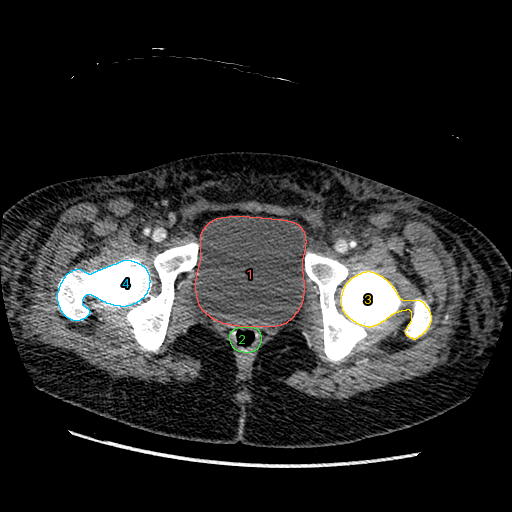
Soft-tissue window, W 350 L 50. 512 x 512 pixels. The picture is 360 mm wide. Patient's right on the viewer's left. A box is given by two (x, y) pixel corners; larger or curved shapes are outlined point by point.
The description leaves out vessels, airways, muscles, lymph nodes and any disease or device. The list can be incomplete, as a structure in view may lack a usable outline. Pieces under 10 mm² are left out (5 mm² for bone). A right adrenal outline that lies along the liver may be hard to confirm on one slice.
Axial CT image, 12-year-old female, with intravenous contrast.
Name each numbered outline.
1: urinary bladder
2: rectum
3: left femoral head
4: right femoral head
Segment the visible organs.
- Right femoral head: outline (122, 260) (131, 260) (146, 268) (150, 282) (143, 298) (131, 305) (120, 306) (106, 303) (87, 294) (82, 300) (90, 311) (85, 318) (72, 320) (62, 313) (57, 301) (57, 292) (67, 273) (81, 269) (90, 274)
- Urinary bladder: outline (229, 216) (287, 220) (298, 224) (304, 231) (303, 300) (298, 311) (286, 323) (276, 326) (231, 325) (213, 319) (199, 306) (195, 279) (200, 261) (200, 234) (212, 220)
- Rectum: (229, 327)-(261, 352)
- Left femoral head: outline (366, 271) (374, 272) (386, 279) (401, 299) (420, 300) (425, 304) (430, 312) (431, 321) (421, 335) (415, 339) (406, 335) (405, 330) (411, 320) (411, 312) (408, 309) (396, 312) (370, 327) (356, 323) (344, 313) (341, 306) (341, 295) (345, 284) (352, 277)
- Other bones: outline (189, 243) (194, 243) (198, 247) (195, 265) (189, 270) (180, 271) (175, 276) (173, 280) (174, 298) (164, 339) (155, 350) (149, 350) (136, 339) (133, 332) (134, 328) (127, 320) (127, 315) (132, 309) (147, 302) (151, 296) (156, 297) (161, 293) (162, 283) (154, 260) (167, 250); outline (309, 253) (332, 259) (347, 269) (348, 274) (336, 286) (334, 292) (335, 307) (339, 314) (360, 325) (366, 332) (366, 335) (338, 360) (331, 360) (324, 351) (320, 289) (305, 270) (305, 257)
- Skin surface: outline (218, 152) (284, 154) (342, 168) (448, 210) (473, 225) (495, 245) (511, 266) (510, 296) (491, 354) (464, 401) (442, 415) (388, 435) (333, 447) (273, 449) (199, 443) (154, 435) (65, 403) (37, 386) (18, 349) (1, 296) (1, 219) (7, 210) (28, 194) (58, 182) (129, 174) (181, 158)